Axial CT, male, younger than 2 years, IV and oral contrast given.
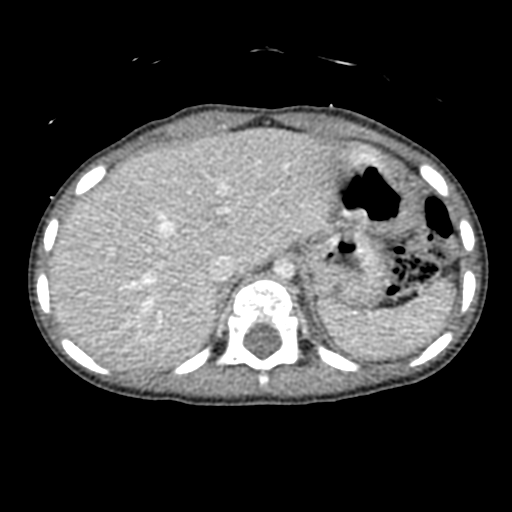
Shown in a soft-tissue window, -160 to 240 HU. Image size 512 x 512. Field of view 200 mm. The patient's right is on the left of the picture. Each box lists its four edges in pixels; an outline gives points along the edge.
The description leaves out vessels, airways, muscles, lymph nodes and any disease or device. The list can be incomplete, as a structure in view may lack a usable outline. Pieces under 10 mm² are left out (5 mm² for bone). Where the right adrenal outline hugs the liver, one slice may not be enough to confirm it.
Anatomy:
- Liver: outline (250, 128) (274, 128) (368, 144) (378, 150) (380, 159) (361, 163) (342, 176) (334, 190) (336, 218) (314, 236) (250, 268) (228, 255) (219, 255) (211, 262) (207, 273) (217, 289) (217, 310) (205, 339) (187, 359) (150, 373) (130, 374) (109, 369) (74, 344) (54, 315) (50, 264) (64, 218) (83, 195) (133, 158) (166, 146)
- Spinal canal: left=245, top=323, right=280, bottom=359
- Stomach: outline (382, 162) (391, 163) (412, 182) (417, 224) (377, 238) (383, 262) (380, 301) (374, 307) (361, 308) (314, 290) (301, 245) (324, 232) (338, 219) (336, 190) (343, 179) (358, 166)
- Spleen: outline (439, 279) (449, 280) (456, 289) (447, 321) (431, 341) (404, 357) (370, 361) (348, 353) (332, 339) (318, 313) (316, 302) (322, 297) (334, 298) (360, 310) (395, 308) (418, 298)
- Large intestine: outline (421, 186) (435, 192) (451, 210) (455, 226) (451, 263) (446, 270) (419, 289) (389, 302) (383, 296) (385, 260) (380, 238) (418, 227) (420, 213) (415, 196) (416, 190)
- Bones: left=37, top=274, right=49, bottom=312; left=44, top=219, right=58, bottom=250; outline (65, 339) (70, 341) (90, 357) (97, 365) (105, 369) (107, 372) (101, 373) (94, 371) (75, 360) (67, 353) (63, 347) (62, 341); left=76, top=166, right=105, bottom=194; left=175, top=349, right=208, bottom=374; outline (258, 280) (276, 282) (284, 287) (289, 295) (292, 305) (288, 314) (297, 319) (295, 329) (297, 357) (292, 363) (278, 363) (268, 369) (255, 368) (244, 362) (219, 363) (229, 345) (228, 320) (230, 316) (236, 315) (233, 309) (235, 296) (243, 287) with a hole (264, 314) (271, 317) (279, 330) (282, 346) (266, 359) (260, 360) (242, 345) (242, 339) (257, 316) (261, 317); left=319, top=347, right=356, bottom=370; outline (447, 333) (451, 335) (451, 339) (445, 347) (433, 357) (424, 362) (416, 365) (411, 365) (411, 363) (417, 359) (430, 345) (441, 336); left=421, top=165, right=447, bottom=195; left=460, top=220, right=474, bottom=250; left=462, top=271, right=475, bottom=310
- Skin surface: outline (202, 104) (258, 107) (315, 105) (351, 110) (403, 134) (446, 166) (477, 216) (488, 266) (487, 289) (479, 319) (467, 341) (448, 363) (414, 383) (349, 399) (300, 405) (208, 406) (114, 393) (86, 381) (56, 356) (36, 324) (27, 284) (32, 241) (50, 200) (83, 162) (104, 147) (148, 122)